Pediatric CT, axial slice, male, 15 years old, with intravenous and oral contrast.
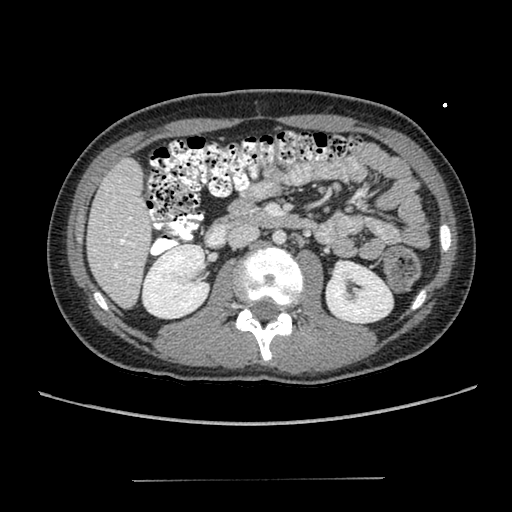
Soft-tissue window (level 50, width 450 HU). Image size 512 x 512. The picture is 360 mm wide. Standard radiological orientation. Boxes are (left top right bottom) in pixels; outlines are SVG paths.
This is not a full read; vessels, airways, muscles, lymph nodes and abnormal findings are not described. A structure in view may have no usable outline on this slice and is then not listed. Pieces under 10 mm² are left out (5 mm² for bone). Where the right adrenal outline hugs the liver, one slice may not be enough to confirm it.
Anatomy:
[{"structure": "liver", "location": ["outline M126 157L133 158L141 168V198L151 220L141 284L137 298L129 308L120 306L105 291L90 269L86 251L87 227L94 198L108 172Z"]},
{"structure": "right kidney", "location": ["outline M182 244H194L203 250L205 261L199 273V279L208 284L209 289L202 303L189 313L177 318H160L149 313L144 306L142 285L153 263L167 251Z"]},
{"structure": "large intestine", "location": ["outline M282 128L297 133L320 130L343 136L359 134L363 143L357 150L337 159H297L286 167L274 163L255 179L249 176L244 189L234 188L225 197L215 196L204 187L200 196L204 217L195 238L158 255L150 254L154 222L143 188L151 169L148 156L155 146L194 134L223 144L251 134H275Z", "(382 244 423 292)"]},
{"structure": "duodenum", "location": ["outline M259 211L273 217L286 215L296 216L310 220L317 226L312 229L304 227H265L251 223H239L228 229L225 242L221 247L211 248L204 243V236L207 230L218 218L236 214H250Z"]},
{"structure": "pancreas", "location": ["(228 198 253 212)"]},
{"structure": "small intestine", "location": ["outline M367 143L404 159L419 180L420 208L427 219L430 237L427 247L393 241L387 243L376 258L344 257L316 239L315 232L337 211L347 215L360 213L401 228L404 226L398 204L383 208L376 203L393 181L373 169H369L359 183L338 180L305 183L287 187L277 197L259 201L240 195L252 182L261 180L275 167L285 173L298 164L334 162L357 152Z"]},
{"structure": "spinal canal", "location": ["(252 301 278 320)"]},
{"structure": "left kidney", "location": ["outline M343 260L366 267L384 282L393 297V307L387 315L375 321L355 323L340 319L330 311L325 297L326 286L334 273L336 264Z"]},
{"structure": "skeleton", "location": ["(94 292 107 309)", "outline M245 309L249 310L252 317L259 323L262 329H264L269 323L276 321L277 317L281 313H285L291 318V332L285 335L276 334L272 338L269 344L271 358L268 360H265L262 357L260 347L255 336L250 331H242L236 326V321L239 314Z", "(244 247 302 304)", "(412 291 425 308)", "(440 225 450 250)"]},
{"structure": "outer skin contour", "location": ["outline M254 88L331 92L391 107L415 122L451 165L463 187L473 219L475 264L461 309L440 338L425 351L377 373L338 383L308 387L273 381L204 383L115 366L87 348L65 320L50 284L46 245L58 193L85 148L119 119L152 104L191 94Z"]}]